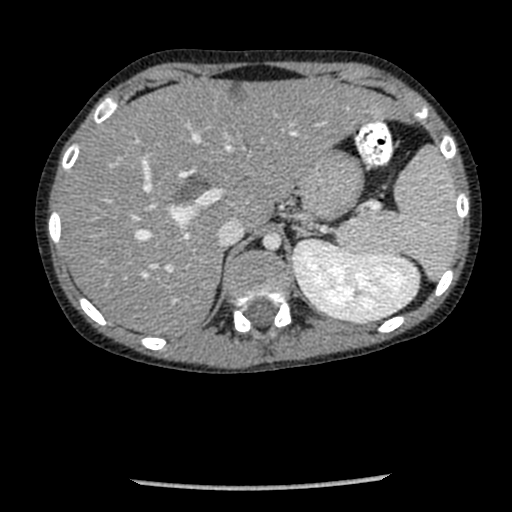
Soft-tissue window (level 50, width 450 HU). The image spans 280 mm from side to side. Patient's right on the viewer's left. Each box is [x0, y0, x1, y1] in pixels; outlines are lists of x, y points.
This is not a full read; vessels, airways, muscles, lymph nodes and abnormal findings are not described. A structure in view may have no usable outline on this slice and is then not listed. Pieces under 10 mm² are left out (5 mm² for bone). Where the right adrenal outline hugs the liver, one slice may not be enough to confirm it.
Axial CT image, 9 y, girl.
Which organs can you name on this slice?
Spinal canal, liver, spleen, stomach, pancreas, large intestine, right adrenal gland, left adrenal gland and left kidney.
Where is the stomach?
Outline 331,149 345,151 359,161 363,171 363,183 359,197 350,209 333,220 323,221 303,208 298,181 320,156.
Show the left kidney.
Outline 307,238 356,254 406,258 419,271 417,291 400,309 380,319 354,322 332,317 307,299 296,280 294,249 298,242.
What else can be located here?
Spinal canal: outline 257,300 268,301 272,303 276,309 276,315 273,320 265,325 256,325 249,321 246,316 246,308 248,305
Liver: outline 198,79 321,79 343,82 387,96 401,106 413,122 370,119 358,123 307,166 289,195 274,205 272,215 264,223 248,231 239,219 225,221 217,233 214,292 205,319 176,333 137,331 104,314 83,293 72,276 62,241 64,189 81,148 112,115 146,94
Spleen: outline 429,144 438,149 451,176 457,222 453,255 443,273 434,281 411,257 399,253 353,251 336,240 339,226 358,214 372,210 398,211 394,197 396,180 415,154
Pancreas: [294, 212, 315, 224]
Large intestine: outline 370,121 383,122 387,126 391,136 391,157 387,162 378,166 369,166 363,162 358,152 354,138 354,130 360,124
Right adrenal gland: [216, 248, 224, 284]
Left adrenal gland: [291, 224, 324, 239]
Skeleton: [49, 213, 60, 241]; [62, 146, 78, 168]; [80, 298, 105, 325]; outline 107,98 109,98 116,104 115,109 109,116 98,123 94,119 94,114 97,108; [142, 337, 165, 350]; [234, 311, 250, 331]; [238, 295, 251, 305]; outline 266,287 271,288 274,292 279,293 283,297 289,310 289,323 283,326 277,326 274,323 274,319 282,303 280,301 275,302 272,299 268,299 261,295 260,292 262,289; [379, 316, 403, 332]; [416, 108, 427, 118]; [436, 270, 452, 295]; [440, 136, 455, 158]; [456, 194, 468, 217]
Outer skin contour: outline 182,48 364,52 395,64 436,99 467,143 475,163 481,196 481,231 471,274 458,302 439,324 419,336 364,355 251,373 199,373 149,365 102,349 73,327 48,282 36,238 36,195 44,165 60,135 106,81 139,58